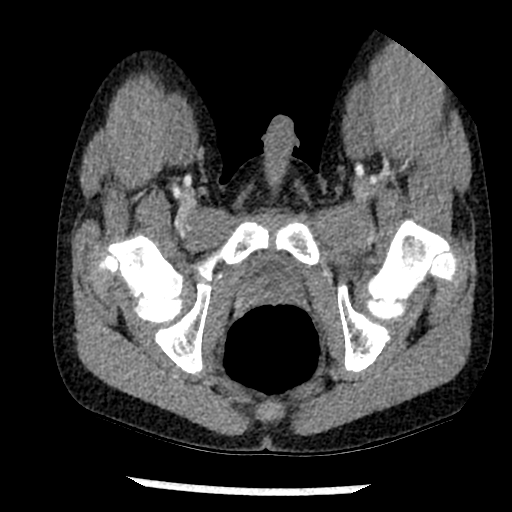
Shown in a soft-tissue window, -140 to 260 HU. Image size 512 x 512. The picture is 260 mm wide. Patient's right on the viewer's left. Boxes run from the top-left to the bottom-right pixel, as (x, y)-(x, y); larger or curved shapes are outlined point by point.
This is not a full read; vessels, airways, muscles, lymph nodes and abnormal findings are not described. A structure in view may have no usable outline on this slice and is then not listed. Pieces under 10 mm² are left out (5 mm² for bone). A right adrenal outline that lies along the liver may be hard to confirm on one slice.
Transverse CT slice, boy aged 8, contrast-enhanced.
Anatomy:
Urinary bladder: outline (264, 254) (280, 255) (292, 265) (303, 287) (304, 294) (302, 297) (291, 300) (256, 300) (242, 295) (241, 285) (246, 271) (258, 257); 6.0 cm²
Rectum: outline (268, 302) (286, 302) (303, 307) (315, 322) (321, 341) (321, 356) (314, 378) (276, 399) (262, 397) (241, 387) (221, 370) (222, 341) (228, 325) (246, 308); 20.2 cm²
Right proximal femur: outline (139, 236) (152, 243) (182, 276) (181, 290) (176, 296) (182, 302) (181, 307) (175, 315) (164, 321) (149, 321) (137, 313) (135, 307) (143, 296) (134, 297) (131, 294) (120, 266) (114, 271) (98, 267) (107, 256) (114, 255) (108, 250) (110, 245); 10.6 cm²
Left proximal femur: outline (408, 221) (447, 242) (449, 253) (454, 259) (454, 271) (447, 280) (427, 270) (417, 286) (403, 300) (401, 313) (390, 317) (378, 317) (368, 308) (368, 301) (373, 297) (368, 289) (368, 282) (382, 269) (396, 233); 11.9 cm²
Other bones: outline (200, 284) (207, 284) (210, 287) (209, 303) (201, 336) (201, 368) (191, 373) (181, 368) (161, 348) (156, 341) (156, 334) (160, 330) (177, 323) (191, 310) (197, 299) (198, 286); outline (246, 222) (253, 222) (267, 231) (267, 245) (265, 247) (253, 250) (236, 263) (228, 263) (219, 257) (213, 265) (211, 277) (206, 279) (201, 274) (199, 269) (200, 267) (211, 258) (217, 256) (236, 229) (241, 224); outline (293, 223) (302, 224) (308, 229) (317, 247) (319, 255) (315, 263) (305, 263) (298, 259) (288, 250) (279, 248) (276, 245) (277, 233) (281, 229); outline (342, 286) (347, 290) (347, 296) (352, 308) (371, 322) (382, 326) (388, 335) (387, 341) (375, 359) (359, 371) (350, 370) (345, 365) (346, 346) (338, 306) (338, 290)
Skin surface: outline (372, 36) (388, 38) (421, 61) (460, 103) (473, 123) (480, 143) (491, 221) (493, 333) (487, 362) (461, 406) (445, 419) (411, 435) (379, 441) (344, 453) (287, 456) (225, 454) (193, 449) (123, 427) (79, 404) (60, 375) (54, 353) (52, 308) (56, 239) (62, 193) (78, 131) (105, 76) (131, 54) (146, 50) (162, 53) (181, 67) (201, 95) (213, 119) (221, 154) (228, 166) (238, 166) (251, 158) (259, 149) (268, 127) (278, 119) (291, 124) (300, 154) (311, 160) (320, 151) (330, 110) (344, 74) (360, 46)